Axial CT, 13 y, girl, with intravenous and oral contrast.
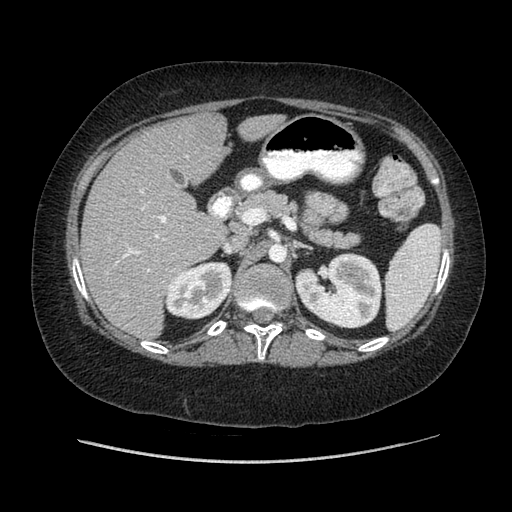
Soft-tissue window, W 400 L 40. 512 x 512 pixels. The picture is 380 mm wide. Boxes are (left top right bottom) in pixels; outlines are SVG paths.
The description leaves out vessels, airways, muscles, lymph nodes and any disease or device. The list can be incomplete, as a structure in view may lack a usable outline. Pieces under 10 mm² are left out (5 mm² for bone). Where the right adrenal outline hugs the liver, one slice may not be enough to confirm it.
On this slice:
Liver at outline M208 112L224 114L227 126L223 144L231 148L230 152L210 176L194 186L176 165L166 169V176L175 188L193 196L199 210L221 221L229 234L212 254L182 267L169 279L163 295L165 321L162 334L156 338L135 335L121 329L104 315L88 287L80 251L86 199L108 160L138 132L161 122Z; outline M271 113H282L285 116V120L271 131L256 139L244 140L240 136L237 131V128L242 121L247 118Z. The right kidney is at outline M210 262H224L230 271L231 283L222 301L210 313L197 318L180 317L170 312L166 306V296L172 280L187 268Z. Gallbladder at outline M171 167L179 169L184 174L187 181L185 186H177L171 181L168 172Z. Duodenum: outline M226 187H230L237 191L239 194V200L232 215L228 219L222 220L213 215L209 211L208 202L213 195Z. Stomach at outline M305 115L333 119L358 138L363 147V156L353 178L346 182H329L308 172L288 183H272L252 192L240 190L236 182L238 175L246 169H259L262 166L260 154L269 136L286 122Z. The pancreas is at outline M260 192H271L290 198L295 202L296 214L293 215L290 213L279 212L262 206L250 207L243 213H238V209L241 203L248 196Z; outline M300 223H305L315 228H328L332 230H348L356 232L361 235V240L358 245L350 248L326 247L312 242L299 228L298 226Z. The spinal canal is at outline M261 307L268 308L272 311L273 314V318L266 324H260L253 318L254 311Z. The left adrenal gland is at (291 240 313 256). Left kidney at outline M345 253L358 254L369 259L377 269L380 280V304L377 314L369 322L356 327L340 326L311 312L300 298L296 286L297 275L301 270L317 271L321 266L328 265L336 256Z. The small intestine is at outline M309 189L321 190L342 200L348 207L347 216L339 223L325 225H314L303 219L301 216V213L304 209L303 199L305 193Z. Large intestine at outline M390 152L398 153L412 166L417 176L415 181L423 190L425 198V204L418 215L411 220L405 234L397 233L395 224L380 214L378 210L380 198L374 195L371 189V179L377 163Z. Spleen at outline M424 223L435 224L441 231L440 256L435 279L427 298L416 314L401 329L391 332L386 327L384 293L386 268L411 230Z. The bones are at outline M74 260L77 261L79 266L87 297L82 293L76 284L73 274L74 271L72 268V263Z; outline M143 341L159 344L163 346L167 351L164 353L150 351L141 344Z; (208 321 225 335); outline M255 298L270 302L274 308L271 306L261 305L253 309H247L240 304L244 302L247 303Z; outline M252 324H255L263 328L271 324L281 325V330L269 341L261 359L258 356V339L256 335L244 329L246 326Z; (306 329 324 340); outline M378 338H386L387 340L380 347L373 350L366 351L359 348L364 344Z; (433 178 437 182); outline M445 252L447 253L446 259L449 260L447 275L439 290L436 291L438 284V275L440 272L442 258Z. Skin surface at outline M214 60L311 62L371 72L393 82L414 98L458 155L471 182L481 219L485 249L483 291L461 347L444 371L418 393L348 421L298 427L231 429L120 409L81 390L51 358L34 313L32 245L40 198L58 157L95 106L123 83L164 66Z.